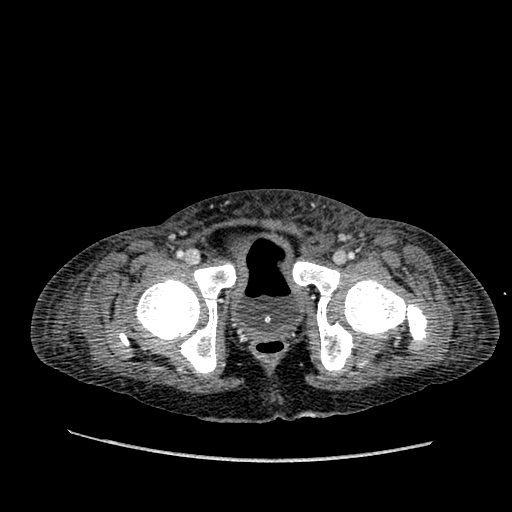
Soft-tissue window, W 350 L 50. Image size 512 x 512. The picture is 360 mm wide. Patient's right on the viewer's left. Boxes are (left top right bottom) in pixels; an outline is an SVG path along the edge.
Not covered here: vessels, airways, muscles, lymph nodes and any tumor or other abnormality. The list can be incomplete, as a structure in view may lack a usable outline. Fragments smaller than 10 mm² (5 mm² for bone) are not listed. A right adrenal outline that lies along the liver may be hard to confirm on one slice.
Axial CT image, 12 y, male.
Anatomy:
The upper right femur is at (119 333 129 346); outline M165 280H175L185 284L195 294L199 303L198 316L191 330L185 335L169 340L155 336L142 324L137 314V306L144 292Z. The bladder is at outline M257 232L278 235L290 247L291 279L301 301L303 314L292 329L283 333L247 334L237 327L232 317L231 300L238 278L237 251L246 237Z. Rectum at (250 339 288 373). Upper left femur at outline M363 280L377 282L405 302L415 306L426 323L425 337L421 340L413 338L406 317L394 327L379 333L368 334L355 331L345 316V299L349 289Z. Remaining bones: outline M226 264L233 267L235 280L229 287H222L215 298L217 314L215 336L216 365L210 372L202 373L180 351V346L198 330L203 329L207 325L209 318L208 307L205 302L207 299L202 295L193 274L202 268Z; outline M299 261L313 263L339 273L338 284L329 295L326 304V319L330 325L337 323L350 334L353 345L344 365L338 370H328L321 361V342L316 316L322 294L314 283L300 285L295 281L293 269Z. Body surface (skin): outline M262 188L319 194L369 216L416 226L437 238L472 272L493 304L499 327L489 356L460 377L363 411L264 423H220L157 409L123 393L78 381L38 357L30 337L32 313L43 288L70 259L99 240L125 230L157 224L206 198Z.